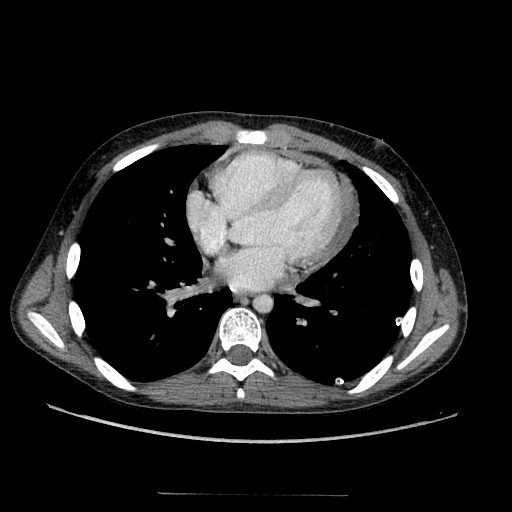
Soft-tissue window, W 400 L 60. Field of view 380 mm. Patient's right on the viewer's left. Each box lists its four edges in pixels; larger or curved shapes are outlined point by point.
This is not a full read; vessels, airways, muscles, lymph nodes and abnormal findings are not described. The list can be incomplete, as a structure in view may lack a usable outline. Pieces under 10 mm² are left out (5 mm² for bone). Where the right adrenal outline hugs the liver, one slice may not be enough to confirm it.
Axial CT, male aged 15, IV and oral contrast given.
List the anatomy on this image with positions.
Vertebral canal: left=228, top=344, right=252, bottom=365
Right lung: outline (191, 145) (223, 148) (198, 171) (185, 194) (185, 221) (199, 253) (201, 268) (192, 283) (179, 281) (176, 287) (157, 291) (158, 284) (149, 279) (145, 289) (165, 301) (163, 311) (168, 318) (178, 311) (176, 303) (180, 302) (182, 309) (183, 300) (201, 294) (228, 290) (231, 304) (219, 316) (206, 351) (192, 365) (159, 379) (137, 381) (111, 365) (88, 335) (86, 319) (76, 294) (76, 276) (82, 256) (82, 228) (92, 203) (115, 174) (155, 152) with a hole (164, 235) (176, 241) (174, 248) (163, 242) (161, 238); area 129.8 cm²
Left lung: outline (345, 164) (362, 172) (383, 193) (401, 220) (409, 241) (411, 293) (405, 312) (393, 319) (398, 328) (397, 334) (383, 356) (352, 379) (337, 375) (331, 383) (323, 383) (295, 371) (280, 358) (270, 342) (266, 321) (277, 296) (289, 296) (297, 305) (306, 308) (324, 306) (319, 299) (301, 293) (298, 288) (306, 285) (310, 278) (316, 278) (315, 275) (342, 251) (360, 224) (360, 198) with a hole (329, 309) (336, 309) (338, 315) (331, 316) with a hole (302, 316) (308, 321) (305, 327) (295, 324) (295, 318); area 89.8 cm²
Heart: outline (253, 149) (279, 152) (327, 167) (341, 178) (348, 196) (343, 226) (326, 253) (295, 281) (268, 291) (234, 287) (221, 278) (196, 246) (186, 211) (188, 192) (203, 175) (225, 158); area 96.1 cm²
Esophagus: left=233, top=289, right=250, bottom=299
Bone: outline (30, 313) (40, 315) (49, 323) (61, 340) (63, 344) (62, 347) (56, 345) (35, 325) (31, 319) (31, 316) (29, 315); left=66, top=244, right=79, bottom=277; left=69, top=302, right=84, bottom=335; outline (96, 358) (108, 364) (134, 388) (126, 389) (112, 383) (98, 369) (95, 363); outline (153, 145) (155, 145) (155, 147) (150, 152) (120, 169) (114, 169) (114, 166) (122, 158) (136, 150); outline (222, 358) (225, 358) (232, 365) (235, 366) (244, 366) (247, 365) (253, 359) (257, 359) (270, 369) (273, 374) (269, 375) (262, 371) (255, 370) (243, 379) (239, 380) (232, 374) (222, 370) (217, 372) (211, 372) (211, 368); left=219, top=308, right=261, bottom=351; left=238, top=131, right=265, bottom=144; left=238, top=388, right=243, bottom=397; outline (390, 356) (392, 360) (389, 367) (376, 382) (364, 390) (350, 392) (359, 384) (366, 374); outline (365, 167) (377, 173) (389, 183) (397, 195) (397, 201) (393, 201) (386, 195) (363, 169); outline (445, 325) (447, 325) (448, 327) (440, 336) (402, 368) (398, 368) (398, 365) (412, 353) (426, 334); left=401, top=308, right=415, bottom=335; left=410, top=260, right=423, bottom=290
Body surface (skin): outline (203, 111) (298, 116) (330, 122) (383, 141) (407, 163) (447, 228) (465, 284) (465, 332) (455, 354) (439, 371) (394, 399) (347, 413) (220, 415) (199, 411) (156, 411) (124, 405) (96, 393) (51, 365) (20, 340) (10, 315) (12, 296) (60, 199) (81, 165) (107, 140) (128, 128) (165, 116)